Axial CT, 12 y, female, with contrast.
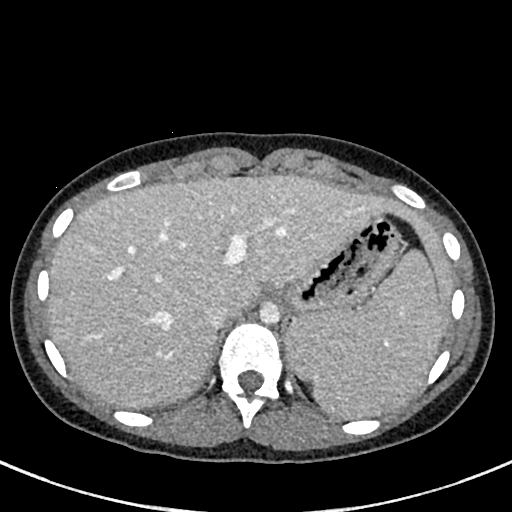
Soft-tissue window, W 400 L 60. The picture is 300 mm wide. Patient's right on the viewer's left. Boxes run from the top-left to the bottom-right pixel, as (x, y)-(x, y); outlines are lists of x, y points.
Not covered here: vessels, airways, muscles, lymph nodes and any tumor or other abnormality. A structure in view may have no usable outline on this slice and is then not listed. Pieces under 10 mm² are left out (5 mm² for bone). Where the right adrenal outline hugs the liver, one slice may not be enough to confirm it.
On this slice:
Liver: outline (274, 175) (309, 177) (344, 191) (374, 193) (400, 202) (422, 216) (437, 233) (451, 260) (448, 322) (442, 314) (430, 258) (418, 233) (402, 217) (384, 212) (365, 221) (306, 275) (263, 287) (227, 325) (217, 342) (204, 381) (187, 398) (162, 407) (136, 409) (108, 403) (80, 388) (72, 379) (64, 355) (47, 330) (50, 259) (59, 238) (78, 212) (100, 198) (155, 184)
Spinal canal: (239, 372)-(263, 391)
Stomach: outline (377, 216) (384, 216) (395, 225) (403, 237) (403, 245) (395, 262) (363, 301) (353, 309) (336, 308) (306, 313) (286, 310) (282, 304) (285, 289) (313, 272) (357, 230)
Spleen: outline (413, 249) (424, 255) (435, 284) (442, 323) (439, 351) (420, 390) (402, 407) (372, 418) (335, 417) (320, 406) (310, 386) (288, 365) (283, 343) (288, 325) (304, 314) (359, 309) (373, 296) (400, 259)
Bones: (37, 271)-(48, 300); outline (46, 340) (49, 340) (55, 346) (64, 361) (66, 374) (65, 376) (62, 375) (52, 363) (46, 351); outline (69, 208) (73, 213) (72, 218) (62, 233) (56, 237) (54, 236) (52, 231) (53, 225) (60, 214); (108, 171)-(139, 190); (114, 411)-(151, 426); outline (243, 324) (256, 324) (272, 334) (281, 363) (279, 376) (275, 383) (278, 392) (275, 398) (255, 393) (264, 382) (263, 375) (257, 370) (246, 369) (238, 374) (237, 382) (242, 392) (236, 395) (245, 398) (249, 403) (255, 399) (262, 401) (248, 427) (244, 425) (238, 406) (222, 388) (224, 379) (220, 363) (226, 339) (233, 330); (343, 420)-(379, 434); outline (395, 186) (402, 186) (414, 192) (420, 197) (424, 206) (422, 208) (419, 208) (405, 202) (398, 197) (394, 192) (393, 188); outline (445, 351) (449, 354) (447, 363) (441, 373) (431, 383) (429, 383) (429, 373) (436, 360); (443, 233)-(460, 259); (451, 290)-(464, 318)
Skin surface: outline (207, 132) (304, 133) (360, 144) (415, 171) (458, 211) (475, 237) (487, 268) (493, 291) (495, 324) (491, 350) (481, 376) (463, 403) (443, 423) (407, 443) (361, 457) (324, 463) (208, 463) (143, 453) (97, 438) (61, 420) (39, 399) (20, 365) (10, 324) (12, 277) (34, 222) (60, 189) (102, 160) (140, 144)